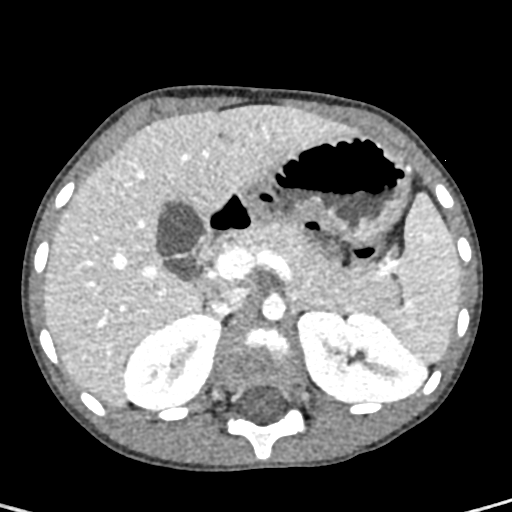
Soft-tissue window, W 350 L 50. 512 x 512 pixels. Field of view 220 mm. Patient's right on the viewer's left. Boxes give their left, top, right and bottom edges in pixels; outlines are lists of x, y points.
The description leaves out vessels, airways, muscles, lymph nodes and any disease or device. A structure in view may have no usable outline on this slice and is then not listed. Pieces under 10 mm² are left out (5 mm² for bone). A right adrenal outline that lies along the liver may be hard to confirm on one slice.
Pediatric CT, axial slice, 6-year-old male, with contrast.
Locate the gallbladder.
Outline (171, 197) (183, 199) (194, 205) (206, 221) (206, 232) (196, 252) (198, 276) (188, 283) (176, 279) (162, 268) (154, 247) (158, 208) (164, 200); 6.4 cm².
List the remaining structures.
Spinal canal: left=236, top=385, right=284, bottom=421
Liver: outline (252, 105) (295, 108) (351, 126) (361, 133) (320, 139) (290, 151) (244, 184) (230, 190) (207, 211) (178, 195) (170, 195) (158, 203) (152, 230) (153, 255) (159, 268) (169, 277) (200, 292) (201, 306) (197, 311) (181, 315) (151, 331) (135, 346) (123, 367) (122, 390) (126, 403) (110, 403) (72, 377) (48, 326) (46, 280) (60, 219) (85, 180) (125, 141) (146, 126) (175, 116); 65.8 cm²
Spleen: outline (422, 191) (431, 199) (451, 237) (460, 268) (458, 303) (451, 336) (444, 353) (432, 363) (413, 355) (384, 319) (405, 302) (397, 266) (405, 249) (408, 215) (416, 196); 15.3 cm²
Stomach: outline (354, 135) (368, 136) (380, 142) (409, 173) (411, 187) (405, 209) (385, 232) (371, 241) (356, 243) (318, 214) (308, 213) (277, 221) (262, 221) (255, 216) (242, 193) (247, 184) (301, 148); 22.3 cm²
Pancreas: outline (275, 223) (294, 227) (309, 253) (324, 264) (342, 269) (366, 268) (391, 279) (399, 289) (399, 304) (384, 314) (359, 311) (339, 313) (305, 305) (294, 291) (291, 270) (280, 254) (266, 248) (248, 249) (236, 240) (249, 234) (259, 224); 11.7 cm²
Duodenum: outline (232, 191) (237, 192) (242, 197) (252, 216) (253, 226) (246, 233) (229, 235) (218, 245) (207, 259) (203, 259) (200, 256) (200, 250) (208, 235) (208, 216) (210, 212); 3.5 cm²
Small intestine: left=295, top=215, right=343, bottom=265; 3.0 cm²
Large intestine: left=350, top=239, right=384, bottom=266; 1.2 cm²
Right kidney: outline (191, 314) (209, 316) (220, 324) (213, 362) (202, 386) (183, 403) (160, 409) (147, 409) (130, 401) (124, 390) (124, 373) (133, 351) (152, 333); 12.2 cm²
Left kidney: outline (308, 312) (332, 312) (343, 320) (357, 313) (375, 316) (404, 349) (426, 367) (424, 382) (411, 395) (387, 402) (345, 402) (327, 394) (310, 377) (298, 336) (297, 322); 16.2 cm²
Bones: left=34, top=242, right=48, bottom=272; left=40, top=330, right=57, bottom=362; left=55, top=182, right=73, bottom=207; left=81, top=392, right=104, bottom=415; left=159, top=407, right=187, bottom=420; outline (292, 410) (296, 410) (300, 414) (303, 429) (294, 434) (284, 435) (277, 438) (271, 445) (270, 453) (266, 458) (259, 458) (256, 455) (253, 445) (244, 435) (233, 434) (228, 431) (228, 423) (230, 420) (235, 421) (242, 419) (257, 426) (265, 427) (278, 422); outline (258, 329) (262, 329) (265, 331) (275, 330) (279, 336) (285, 339) (287, 345) (285, 351) (284, 352) (280, 348) (270, 349) (264, 343) (247, 343) (246, 342) (248, 335) (253, 330); left=350, top=403, right=380, bottom=414; left=423, top=371, right=440, bottom=394; left=436, top=184, right=453, bottom=207; left=457, top=238, right=471, bottom=261; left=457, top=309, right=469, bottom=335
Skin surface: outline (194, 84) (306, 90) (376, 106) (406, 124) (425, 143) (461, 192) (481, 253) (483, 291) (477, 332) (466, 363) (445, 399) (429, 416) (389, 443) (320, 468) (261, 469) (228, 474) (169, 471) (137, 463) (107, 447) (70, 415) (46, 382) (30, 347) (21, 307) (22, 263) (41, 200) (72, 155) (114, 111) (147, 92)